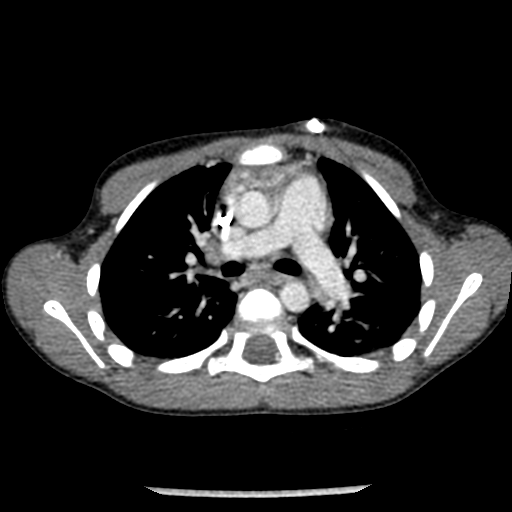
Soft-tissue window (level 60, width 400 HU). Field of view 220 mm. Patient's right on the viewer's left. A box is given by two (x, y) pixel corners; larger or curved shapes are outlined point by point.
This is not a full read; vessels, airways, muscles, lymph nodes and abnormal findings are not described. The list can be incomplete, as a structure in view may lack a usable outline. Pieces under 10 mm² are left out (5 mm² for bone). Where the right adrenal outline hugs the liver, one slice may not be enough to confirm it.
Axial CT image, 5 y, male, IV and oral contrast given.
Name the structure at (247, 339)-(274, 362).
Spinal canal.
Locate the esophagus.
At (250, 267)-(283, 287).
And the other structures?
Right lung: outline (218, 162) (225, 162) (230, 168) (203, 243) (203, 254) (211, 265) (237, 261) (243, 266) (232, 283) (237, 294) (233, 318) (215, 341) (199, 351) (165, 359) (142, 356) (111, 332) (102, 314) (98, 287) (103, 258) (134, 211) (159, 184) (190, 166)
Left lung: outline (322, 159) (348, 168) (374, 192) (411, 242) (420, 272) (419, 306) (399, 336) (386, 345) (348, 354) (318, 345) (307, 338) (299, 326) (302, 315) (316, 308) (328, 318) (328, 328) (334, 330) (350, 309) (357, 286) (368, 276) (362, 264) (354, 260) (351, 251) (338, 254) (330, 244) (335, 217) (328, 185) (319, 166)
Thymus: outline (301, 164) (303, 165) (297, 171) (274, 185) (266, 188) (246, 190) (239, 194) (229, 205) (226, 205) (221, 201) (221, 191) (224, 184) (239, 168) (258, 165) (298, 166)
Skeleton: outline (49, 300) (55, 300) (62, 306) (71, 322) (103, 363) (103, 367) (100, 367) (97, 364) (73, 331) (61, 320) (50, 315) (44, 309) (44, 304); (86, 264)-(99, 295); (88, 311)-(104, 340); (108, 344)-(132, 366); outline (152, 183) (154, 183) (153, 187) (137, 205) (125, 223) (117, 231) (116, 225) (124, 210) (130, 202) (147, 185); outline (224, 330) (227, 334) (226, 341) (222, 345) (214, 349) (203, 360) (199, 367) (178, 373) (165, 372) (158, 368) (161, 364) (165, 362) (190, 356) (208, 348) (219, 339); outline (268, 325) (272, 325) (275, 330) (283, 332) (290, 352) (303, 359) (310, 359) (311, 367) (281, 373) (265, 381) (259, 381) (236, 371) (222, 370) (213, 374) (209, 372) (208, 363) (210, 359) (225, 357) (233, 347) (234, 336) (237, 332) (249, 334) (241, 353) (241, 358) (244, 361) (257, 366) (277, 364) (282, 356) (275, 340) (263, 331); (239, 289)-(281, 321); (240, 145)-(281, 164); outline (294, 327) (304, 339) (325, 352) (340, 357) (359, 357) (372, 360) (377, 363) (377, 367) (368, 372) (353, 372) (345, 370) (323, 356) (319, 357) (318, 354) (311, 348) (296, 341) (292, 337) (292, 328); outline (365, 174) (373, 178) (385, 190) (397, 207) (399, 216) (395, 215) (388, 208) (367, 181) (364, 175); (393, 338)-(415, 360); (419, 300)-(434, 331); (420, 252)-(433, 286); outline (472, 273) (478, 273) (481, 275) (482, 280) (480, 284) (476, 290) (468, 296) (453, 313) (432, 350) (428, 355) (425, 355) (424, 353) (426, 349) (455, 303) (463, 283) (466, 278)
Outer skin contour: outline (312, 118) (338, 120) (385, 138) (408, 156) (431, 191) (444, 204) (510, 233) (510, 304) (491, 333) (464, 357) (409, 396) (380, 409) (322, 416) (191, 418) (140, 411) (75, 381) (48, 365) (17, 332) (1, 303) (1, 268) (28, 244) (71, 228) (85, 212) (100, 175) (118, 157) (145, 144) (175, 136) (259, 128)